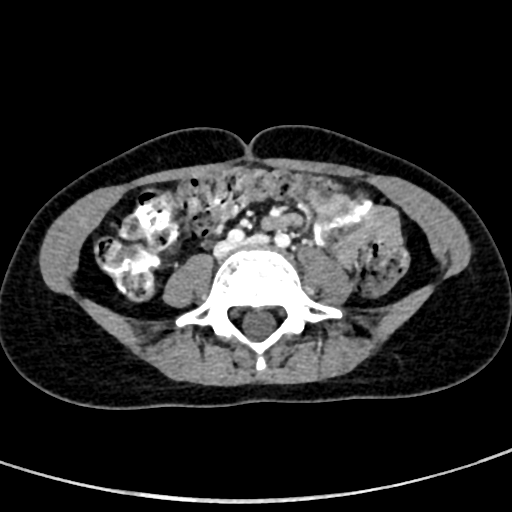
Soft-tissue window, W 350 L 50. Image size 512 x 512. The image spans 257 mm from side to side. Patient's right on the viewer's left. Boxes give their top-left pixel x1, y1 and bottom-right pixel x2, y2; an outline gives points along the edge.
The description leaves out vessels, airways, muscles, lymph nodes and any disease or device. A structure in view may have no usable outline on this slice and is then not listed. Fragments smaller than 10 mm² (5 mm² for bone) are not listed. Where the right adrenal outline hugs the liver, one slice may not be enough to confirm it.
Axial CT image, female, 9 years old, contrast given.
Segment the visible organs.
Small intestine at x1=259 y1=211 x2=303 y2=231; outline [310, 188, 322, 195, 344, 192, 352, 198, 368, 199, 374, 204, 397, 208, 403, 243, 394, 245, 380, 237, 369, 240, 361, 257, 357, 276, 355, 279, 351, 277, 333, 255, 314, 241, 314, 213, 304, 199]. Large intestine: outline [240, 165, 269, 171, 283, 168, 295, 173, 324, 175, 347, 188, 364, 188, 370, 195, 353, 197, 344, 191, 323, 194, 310, 187, 294, 203, 269, 197, 246, 203, 235, 218, 224, 219, 205, 238, 189, 239, 175, 253, 161, 254, 161, 265, 152, 274, 154, 294, 149, 300, 134, 303, 124, 297, 112, 279, 99, 268, 93, 254, 95, 240, 101, 235, 114, 233, 111, 220, 129, 214, 136, 205, 136, 194, 141, 190, 174, 190, 185, 177, 209, 175]; x1=356 y1=239 x2=410 y2=298. Skeleton at outline [242, 250, 267, 250, 279, 254, 295, 271, 302, 291, 312, 301, 339, 310, 341, 316, 314, 322, 305, 319, 301, 331, 283, 333, 261, 353, 233, 334, 228, 337, 217, 334, 209, 323, 177, 325, 180, 317, 206, 301, 221, 266] with a hole [232, 305, 281, 305, 288, 316, 267, 339, 251, 343, 227, 318, 226, 310]; x1=256 y1=357 x2=265 y2=370. The outer skin contour is at outline [289, 124, 326, 128, 399, 156, 442, 180, 475, 210, 510, 269, 511, 282, 510, 336, 481, 370, 446, 389, 404, 398, 118, 410, 85, 407, 49, 395, 27, 381, 1, 354, 1, 273, 32, 218, 58, 191, 99, 164, 171, 131, 211, 127, 249, 136].